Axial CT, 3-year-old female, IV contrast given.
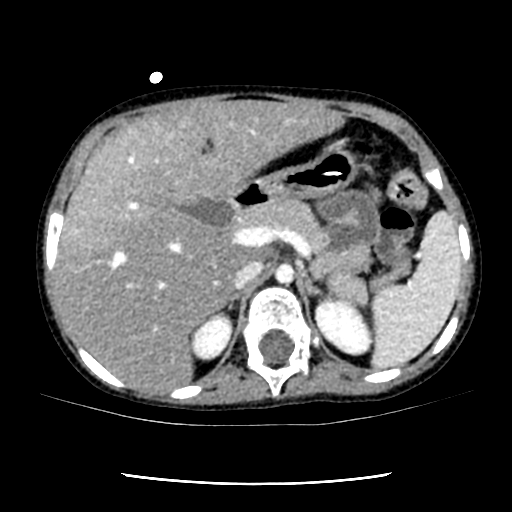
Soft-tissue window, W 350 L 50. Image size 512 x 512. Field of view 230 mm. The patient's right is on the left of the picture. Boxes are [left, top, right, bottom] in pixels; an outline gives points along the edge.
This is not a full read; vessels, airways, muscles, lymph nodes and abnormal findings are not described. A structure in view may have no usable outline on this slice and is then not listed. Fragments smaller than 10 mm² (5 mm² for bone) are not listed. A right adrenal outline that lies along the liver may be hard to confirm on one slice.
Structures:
Spinal canal: outline 273,329 281,330 293,345 285,361 266,361 259,349 259,345 264,337 270,330
Liver: outline 226,101 310,105 339,114 346,124 273,160 224,197 192,197 176,206 179,215 207,228 232,231 229,242 233,245 271,247 276,251 269,261 255,260 240,265 232,274 233,289 226,302 191,330 188,346 193,364 192,378 171,391 140,391 124,383 71,338 56,312 56,263 68,205 92,154 122,125 158,112; about 90.6 cm² on this slice
Gallbladder: outline 208,197 221,198 225,200 231,208 232,219 231,223 227,227 216,228 205,225 189,215 182,214 178,209 178,207 184,202 193,199; about 2.5 cm² on this slice
Spleen: outline 440,210 445,210 451,218 460,252 459,282 451,310 434,338 416,356 391,367 373,367 375,332 371,300 382,290 411,284 412,275 423,257 420,244 424,231 432,215; about 16.2 cm² on this slice
Stomach: outline 336,150 350,152 357,161 358,171 345,187 325,196 318,198 289,197 290,191 286,184 267,176 267,174 302,164 321,154; about 5.6 cm² on this slice
Pancreas: outline 287,199 297,199 304,202 327,231 329,241 322,250 318,252 314,251 305,237 293,229 273,228 263,224 255,224 236,230 231,228 236,213 264,210; outline 334,272 342,272 361,277 364,280 367,289 367,302 364,304 355,303 342,299 332,293 326,283 326,280; about 6.8 cm² on this slice
Duodenum: outline 262,177 280,182 287,188 288,194 282,200 264,208 247,211 239,211 235,209 230,203 229,196 242,184 249,180; about 2.9 cm² on this slice
Small intestine: outline 363,179 379,188 390,203 417,216 411,255 389,266 381,261 371,246 371,260 362,272 336,269 324,280 316,281 310,273 310,264 332,239 315,204 350,189; [350, 137, 376, 159]; about 14.7 cm² on this slice
Large intestine: outline 405,258 407,258 411,264 411,272 409,276 370,295 370,277 377,272 392,268; outline 395,168 404,168 413,171 428,187 429,200 425,209 416,211 397,205 390,200 387,193 388,181 392,170; about 4.5 cm² on this slice
Right adrenal gland: [227, 292, 240, 310]
Left adrenal gland: [305, 278, 324, 297]
Right kidney: outline 218,312 225,312 229,315 232,323 231,335 225,349 219,356 208,361 204,361 197,358 192,353 190,346 191,337 194,330 201,323; about 3.1 cm² on this slice
Left kidney: outline 325,299 342,300 351,304 359,311 372,335 372,345 368,352 357,356 347,354 335,347 324,337 316,324 315,308 321,300; about 4.8 cm² on this slice
Skeleton: outline 54,213 62,216 63,222 58,238 56,257 53,265 50,268 47,264 46,259 46,241 50,216; outline 81,349 88,353 115,377 122,385 116,386 111,384 94,373 82,359 80,355; [172, 385, 200, 398]; outline 269,288 285,290 295,297 301,316 310,330 309,354 306,359 307,372 300,369 291,374 281,384 276,395 273,394 268,382 248,365 249,352 244,333 249,323 250,307 254,298 with a hole 268,326 284,326 295,337 295,349 290,358 291,364 280,371 268,369 261,362 261,356 257,350 257,338 260,332; [365, 369, 399, 382]; [425, 169, 442, 188]; [433, 318, 457, 353]; [458, 225, 469, 259]
Outer skin contour: outline 218,84 331,88 369,94 408,115 441,153 473,212 481,249 481,284 475,313 463,340 450,359 427,380 400,395 374,402 309,403 259,410 193,412 152,407 112,396 90,383 64,355 46,320 36,272 38,222 60,163 80,133 95,118 117,104 162,88